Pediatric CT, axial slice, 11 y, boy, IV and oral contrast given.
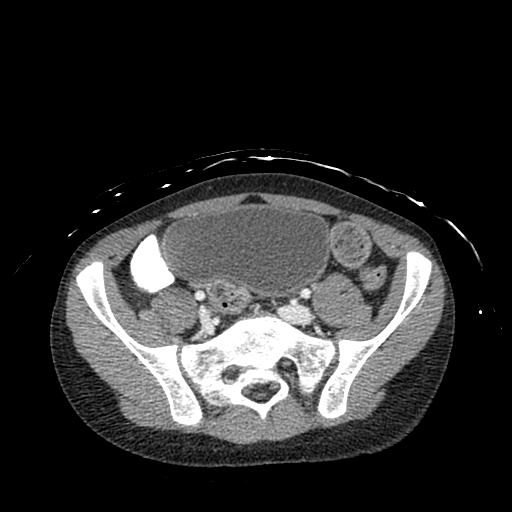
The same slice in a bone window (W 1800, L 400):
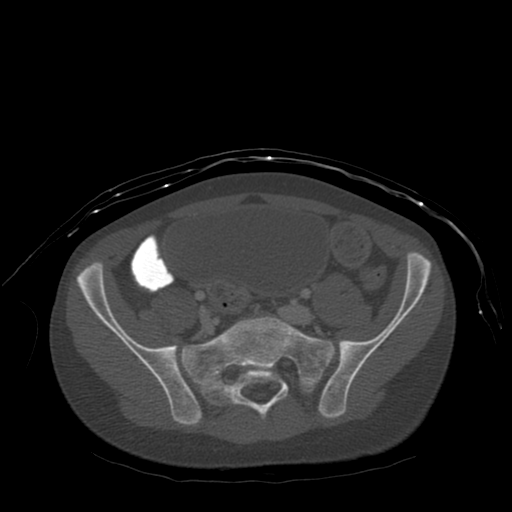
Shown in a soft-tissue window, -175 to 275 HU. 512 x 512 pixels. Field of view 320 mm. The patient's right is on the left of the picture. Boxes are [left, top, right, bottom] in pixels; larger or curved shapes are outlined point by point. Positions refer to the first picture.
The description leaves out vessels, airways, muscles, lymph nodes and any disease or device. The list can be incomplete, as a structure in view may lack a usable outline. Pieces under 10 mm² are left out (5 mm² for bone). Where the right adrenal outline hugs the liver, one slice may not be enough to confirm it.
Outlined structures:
Small intestine at outline 149,235 155,236 159,255 173,277 173,281 171,283 155,291 150,291 142,287 134,277 131,270 131,259 134,252 141,242; 6.0 cm². The large intestine is at outline 219,278 237,284 249,291 251,295 250,302 242,312 233,315 220,313 211,306 207,293 203,288 195,287 189,289 186,286 186,283 189,281 197,284 206,284; outline 338,221 351,221 370,234 372,244 365,263 367,265 371,263 382,263 386,267 386,278 383,284 377,289 373,291 363,290 359,277 359,271 361,269 349,269 342,266 335,259 331,251 330,231 333,224; 14.4 cm². The urinary bladder is at outline 245,205 276,207 320,216 327,225 329,242 322,274 291,293 268,296 226,277 192,281 169,269 162,252 162,240 170,225; 45.8 cm². Bones: outline 95,261 103,265 107,301 115,319 126,333 144,346 154,348 174,344 177,346 175,353 177,365 201,412 197,423 187,425 174,420 168,399 159,382 88,305 76,277; outline 266,316 286,321 308,336 330,341 335,352 330,366 313,388 305,391 298,366 291,358 282,355 270,369 286,383 287,395 274,403 263,418 255,409 243,404 229,402 222,407 210,404 200,385 193,381 182,365 182,348 209,341 241,320 with a hole 233,363 255,368 241,374 235,382 224,384 218,375 with a hole 269,379 278,381 281,387 264,404 253,402 240,393 251,382; outline 412,251 421,254 431,263 428,280 420,298 359,369 350,384 345,411 333,418 323,416 318,406 322,391 339,363 338,342 343,339 354,341 371,339 393,319 404,294 406,256. Skin surface at outline 263,169 301,174 347,190 410,220 431,237 447,271 455,304 451,352 433,401 417,424 397,442 379,451 344,460 248,467 184,467 152,461 120,449 95,433 79,417 68,402 54,368 50,322 60,280 71,256 95,232 169,192 216,176.